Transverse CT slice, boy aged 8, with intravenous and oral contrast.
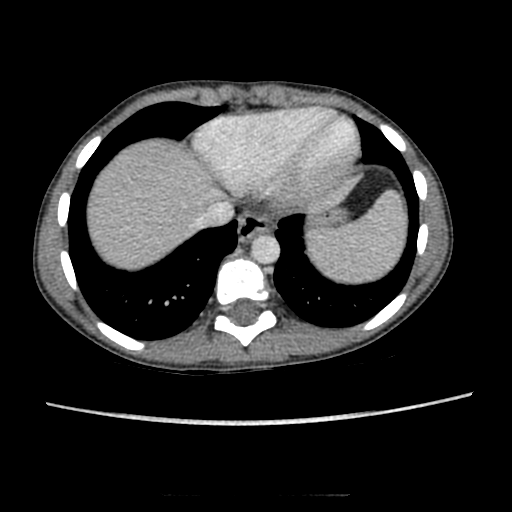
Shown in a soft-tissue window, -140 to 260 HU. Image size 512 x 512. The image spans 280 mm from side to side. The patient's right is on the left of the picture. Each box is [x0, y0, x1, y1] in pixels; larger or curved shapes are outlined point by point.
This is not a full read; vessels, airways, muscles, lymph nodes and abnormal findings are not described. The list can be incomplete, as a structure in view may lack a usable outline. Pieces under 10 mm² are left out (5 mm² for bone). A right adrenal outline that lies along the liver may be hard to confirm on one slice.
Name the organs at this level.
Right lung, liver, heart, spinal canal, esophagus, left lung, stomach and spleen.
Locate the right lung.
Outline 163,102 218,107 220,111 181,137 143,137 127,143 107,160 95,174 85,198 83,214 89,245 104,265 127,274 155,266 203,230 230,223 233,225 233,248 220,259 213,288 197,316 186,327 158,339 141,339 107,323 86,300 70,256 68,216 80,173 97,148 114,129 137,112 with a hole 173,294 178,299 171,300 166,308 163,301.
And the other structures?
Liver: outline 150,138 185,142 228,197 233,214 222,225 193,233 146,267 120,269 103,260 92,243 87,224 88,197 98,174 116,154 127,146; outline 358,172 361,172 362,176 339,203 319,214 309,213 304,209 305,206 313,198
Heart: outline 286,105 320,105 347,114 359,133 361,157 287,209 252,207 231,195 214,179 194,147 192,136 200,126 226,112
Spinal canal: [229, 299, 259, 325]
Esophagus: [239, 214, 263, 240]
Left lung: outline 358,120 370,124 383,135 401,155 411,175 417,195 415,253 403,285 375,313 352,325 318,325 301,317 274,283 274,270 282,251 276,237 281,220 296,214 301,216 299,237 303,254 322,278 339,286 365,286 384,279 396,268 408,243 410,214 402,183 388,165 363,160
Stomach: [304, 206, 351, 230]
Spleen: outline 387,189 396,190 404,198 407,211 405,243 394,265 381,277 362,283 335,281 326,277 306,252 305,233 334,230 356,221
Skeleton: [57, 193, 69, 225]; [60, 252, 75, 288]; [76, 137, 99, 167]; outline 100,323 105,324 114,330 141,343 143,346 138,350 132,350 116,343 102,333 98,327 98,324; outline 265,311 270,311 274,315 275,323 271,327 259,332 246,345 243,345 235,336 230,333 220,329 216,329 214,326 216,318 218,316 226,317 236,326 246,327 253,325 258,320 260,315; [217, 259, 267, 304]; outline 402,294 405,297 403,303 390,317 384,322 371,329 365,328 365,326 380,311; [381, 125, 405, 150]; [413, 171, 427, 199]; [417, 224, 428, 253]
Outer skin contour: outline 185,80 277,80 337,88 364,100 402,130 435,170 447,199 452,224 452,249 447,268 421,305 375,341 349,353 322,361 239,373 174,373 149,369 105,350 69,325 46,301 34,276 34,234 46,190 77,141 121,102 147,88